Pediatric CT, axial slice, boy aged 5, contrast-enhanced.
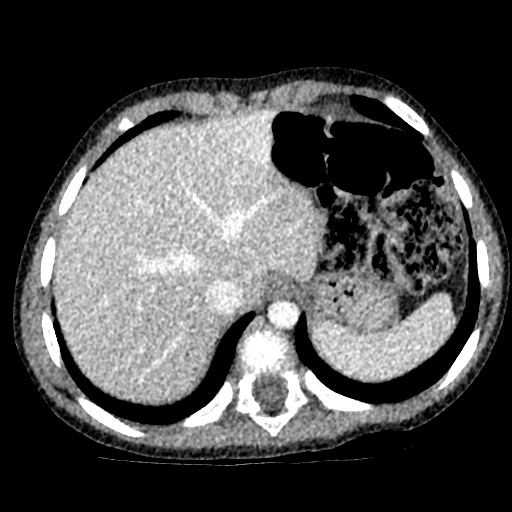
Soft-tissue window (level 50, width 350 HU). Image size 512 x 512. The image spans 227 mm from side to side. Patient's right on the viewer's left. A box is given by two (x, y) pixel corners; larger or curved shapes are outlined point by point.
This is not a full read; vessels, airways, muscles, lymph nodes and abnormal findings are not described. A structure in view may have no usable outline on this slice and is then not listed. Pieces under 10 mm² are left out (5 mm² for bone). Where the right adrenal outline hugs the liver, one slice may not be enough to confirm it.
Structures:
Liver at outline (259, 109) (270, 111) (268, 149) (271, 163) (285, 179) (307, 195) (315, 207) (318, 237) (310, 273) (300, 277) (285, 269) (270, 268) (258, 297) (229, 320) (201, 375) (186, 393) (157, 403) (132, 401) (110, 393) (98, 385) (75, 358) (56, 310) (56, 255) (74, 202) (91, 175) (112, 154) (139, 135) (180, 122). Right lung at outline (248, 314) (251, 314) (251, 318) (236, 339) (227, 371) (211, 398) (194, 411) (167, 423) (138, 421) (103, 407) (76, 382) (64, 356) (63, 347) (76, 370) (91, 386) (105, 396) (143, 408) (168, 408) (188, 399) (198, 390) (212, 367) (222, 340) (229, 330); outline (158, 113) (170, 113) (170, 115) (158, 123) (155, 123) (148, 127) (142, 127) (135, 134) (122, 141) (115, 148) (113, 148) (113, 146) (128, 132) (137, 127) (140, 127) (147, 119). Spinal canal: (251, 375)-(288, 410). Esophagus at (265, 271)-(301, 298). Large intestine at outline (278, 109) (368, 118) (422, 141) (450, 178) (461, 211) (463, 247) (450, 275) (429, 291) (411, 297) (372, 273) (347, 268) (316, 270) (320, 241) (320, 216) (316, 202) (276, 167) (271, 156) (270, 123). Stomach at outline (335, 271) (356, 272) (387, 282) (397, 298) (397, 314) (394, 321) (383, 329) (366, 331) (326, 317) (312, 320) (301, 299) (303, 286) (317, 275). The spleen is at outline (438, 292) (451, 298) (454, 313) (451, 333) (416, 365) (392, 377) (373, 381) (342, 373) (324, 359) (312, 341) (312, 328) (320, 320) (345, 324) (363, 332) (380, 332) (400, 322). Bones: (40, 240)-(55, 284); (42, 315)-(59, 363); (60, 169)-(84, 212); outline (83, 399) (91, 402) (123, 424) (136, 430) (139, 432) (139, 435) (132, 436) (121, 433) (98, 421) (84, 409) (81, 404) (81, 400); (120, 119)-(131, 129); outline (225, 384) (228, 384) (231, 388) (231, 399) (222, 410) (219, 416) (216, 419) (202, 425) (187, 425) (186, 421) (193, 414) (206, 406) (218, 394); outline (265, 332) (279, 339) (283, 346) (283, 355) (278, 361) (277, 367) (261, 370) (251, 384) (251, 394) (258, 406) (257, 413) (260, 416) (272, 418) (283, 414) (287, 410) (288, 383) (284, 376) (286, 372) (296, 375) (299, 387) (305, 396) (305, 401) (275, 434) (270, 433) (260, 425) (249, 413) (238, 409) (239, 383) (252, 370) (243, 357) (246, 342) (252, 335); outline (308, 372) (311, 373) (323, 385) (333, 392) (361, 402) (365, 404) (367, 407) (359, 411) (346, 411) (334, 409) (327, 406) (307, 386) (305, 376); outline (390, 98) (400, 101) (416, 113) (425, 124) (427, 130) (425, 132) (418, 130) (397, 114) (387, 103) (388, 99); outline (475, 332) (477, 332) (478, 337) (475, 349) (471, 357) (459, 373) (451, 381) (443, 385) (442, 384) (452, 365) (471, 335); (452, 172)-(471, 206); (477, 242)-(489, 285). Skin surface: outline (318, 66) (360, 70) (404, 90) (451, 138) (483, 183) (510, 239) (511, 263) (510, 302) (483, 366) (449, 406) (421, 425) (375, 433) (319, 452) (263, 459) (161, 459) (113, 449) (78, 432) (54, 411) (36, 385) (20, 353) (13, 323) (14, 288) (24, 243) (38, 208) (66, 159) (107, 109) (142, 88) (182, 78) (241, 78).